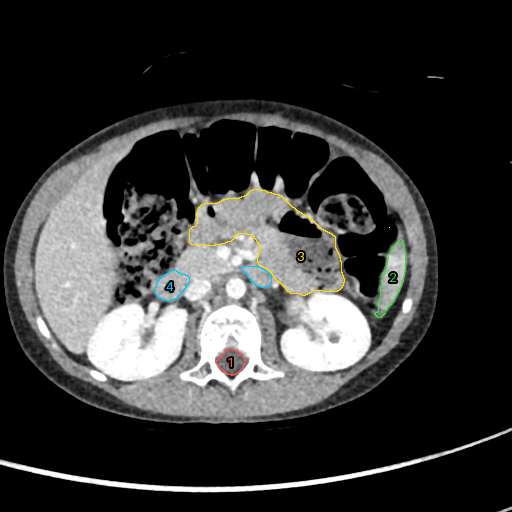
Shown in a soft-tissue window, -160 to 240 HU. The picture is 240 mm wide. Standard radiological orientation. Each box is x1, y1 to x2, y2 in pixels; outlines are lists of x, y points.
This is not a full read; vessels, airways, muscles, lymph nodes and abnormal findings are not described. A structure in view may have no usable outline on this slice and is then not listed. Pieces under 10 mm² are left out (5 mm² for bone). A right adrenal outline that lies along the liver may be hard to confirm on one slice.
Transverse CT slice, 5 y, girl, with contrast.
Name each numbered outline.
1: spinal canal
2: spleen
3: small intestine
4: duodenum
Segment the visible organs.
Liver: outline [122, 148, 128, 151, 111, 168, 100, 202, 101, 234, 111, 252, 113, 264, 111, 299, 93, 326, 82, 351, 77, 353, 59, 339, 40, 304, 34, 269, 36, 249, 46, 220, 67, 189, 100, 160]
Right kidney: outline [129, 303, 135, 303, 143, 310, 139, 328, 140, 349, 147, 349, 154, 344, 154, 325, 162, 313, 180, 308, 186, 311, 184, 336, 177, 357, 158, 375, 133, 381, 116, 378, 100, 370, 90, 360, 86, 347, 104, 316]
Large intestine: outline [216, 119, 270, 124, 322, 136, 352, 156, 371, 176, 383, 192, 399, 226, 399, 234, 385, 256, 379, 276, 374, 310, 367, 309, 346, 278, 337, 236, 319, 224, 308, 204, 303, 200, 292, 200, 282, 191, 260, 187, 215, 197, 204, 197, 190, 187, 188, 193, 195, 205, 195, 222, 187, 228, 187, 245, 175, 266, 157, 278, 153, 291, 141, 301, 131, 300, 110, 307, 116, 274, 114, 255, 104, 236, 102, 206, 114, 167, 129, 154, 132, 143, 139, 138, 165, 130, 195, 133]
Duodenum: outline [171, 270, 176, 270, 182, 274, 187, 275, 189, 277, 189, 282, 183, 291, 176, 298, 171, 300, 165, 300, 156, 295, 155, 287, 159, 278]; x1=242 y1=266 x2=271 y2=287
Pancreas: outline [192, 246, 203, 246, 212, 248, 215, 255, 230, 263, 233, 269, 224, 271, 211, 277, 196, 277, 178, 270, 177, 264, 181, 255, 185, 250]
Small intestine: outline [252, 189, 281, 195, 335, 236, 344, 278, 339, 290, 313, 290, 305, 295, 290, 293, 258, 264, 260, 247, 250, 234, 239, 233, 231, 241, 215, 245, 189, 242, 189, 229, 197, 222, 197, 209, 201, 204, 238, 198]
Spinal canal: outline [227, 348, 232, 348, 238, 351, 245, 360, 243, 367, 237, 373, 232, 375, 225, 373, 216, 363, 216, 360, 222, 355]
Left kidney: outline [315, 291, 334, 293, 346, 298, 361, 311, 368, 323, 371, 334, 369, 346, 363, 356, 349, 367, 327, 372, 312, 371, 290, 363, 281, 351, 282, 334, 296, 326, 303, 326, 322, 336, 331, 336, 339, 331, 338, 327, 312, 308, 304, 308, 296, 316, 286, 312, 285, 302, 289, 297, 296, 295, 307, 298]
Spleen: outline [399, 239, 403, 241, 405, 251, 405, 271, 403, 281, 399, 291, 385, 313, 381, 317, 377, 317, 374, 313, 378, 310, 377, 302, 380, 297, 381, 280, 386, 268, 388, 254]
Bones: x1=37 y1=318 x2=49 y2=336; x1=91 y1=371 x2=105 y2=380; outline [233, 304, 255, 317, 261, 336, 259, 348, 261, 360, 269, 368, 283, 374, 269, 379, 248, 377, 234, 388, 214, 378, 202, 385, 182, 379, 180, 375, 193, 369, 200, 361, 199, 336, 205, 319, 212, 312] with a hole [232, 347, 242, 350, 249, 361, 230, 381, 217, 367, 214, 358, 224, 348]; x1=403 y1=300 x2=411 y2=311
Skin surface: outline [224, 98, 270, 99, 321, 113, 369, 139, 406, 173, 426, 205, 435, 233, 437, 296, 429, 326, 412, 352, 375, 387, 346, 403, 305, 417, 243, 424, 161, 423, 96, 408, 52, 382, 23, 351, 1, 296, 1, 247, 32, 186, 53, 162, 76, 144, 119, 120, 152, 108, 191, 100]